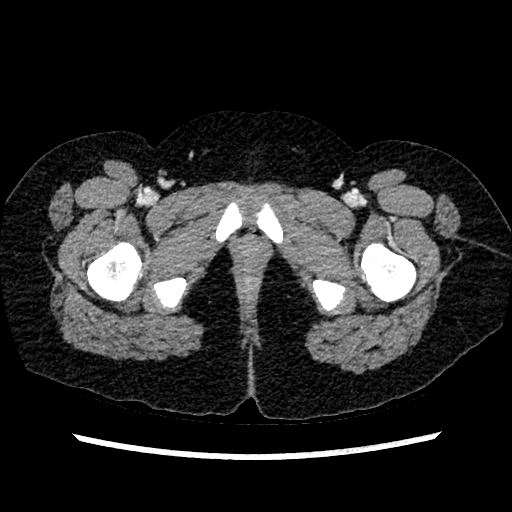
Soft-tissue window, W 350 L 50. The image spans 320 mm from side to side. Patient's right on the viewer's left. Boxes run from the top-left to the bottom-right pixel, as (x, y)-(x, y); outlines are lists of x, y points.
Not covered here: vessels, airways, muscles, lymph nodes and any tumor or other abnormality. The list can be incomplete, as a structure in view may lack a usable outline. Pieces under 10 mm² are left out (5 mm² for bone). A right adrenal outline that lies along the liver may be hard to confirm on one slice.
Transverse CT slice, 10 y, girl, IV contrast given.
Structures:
[{"structure": "right proximal femur", "location": ["outline (121, 241) (128, 242) (135, 249) (143, 262) (144, 272) (124, 300) (111, 301) (93, 289) (88, 280) (87, 271) (93, 261) (114, 248)"]},
{"structure": "left proximal femur", "location": ["outline (373, 243) (379, 244) (404, 257) (415, 268) (416, 276) (412, 287) (399, 299) (386, 302) (378, 297) (371, 289) (367, 277) (361, 268) (360, 263) (364, 250) (369, 244)"]},
{"structure": "other bones", "location": ["outline (178, 277) (183, 278) (185, 280) (185, 289) (178, 302) (173, 307) (165, 306) (157, 296) (156, 291) (154, 289) (154, 284)", "outline (231, 203) (234, 203) (237, 207) (241, 216) (241, 224) (225, 239) (220, 241) (215, 236) (216, 228) (224, 212)", "outline (265, 204) (269, 206) (282, 229) (282, 239) (280, 242) (276, 242) (270, 238) (259, 227) (257, 223) (257, 215) (262, 210)", "outline (319, 279) (336, 283) (344, 288) (342, 298) (339, 301) (339, 303) (329, 310) (323, 307) (313, 289) (312, 284) (315, 280)"]},
{"structure": "skin surface", "location": ["outline (225, 110) (290, 112) (321, 124) (358, 148) (384, 140) (403, 140) (430, 146) (458, 160) (483, 185) (510, 223) (510, 297) (499, 326) (423, 389) (371, 409) (313, 419) (270, 419) (250, 403) (225, 415) (185, 415) (138, 403) (115, 401) (33, 373) (22, 358) (1, 297) (1, 214) (18, 182) (43, 155) (68, 140) (100, 132) (126, 131) (155, 142) (190, 120)"]}]